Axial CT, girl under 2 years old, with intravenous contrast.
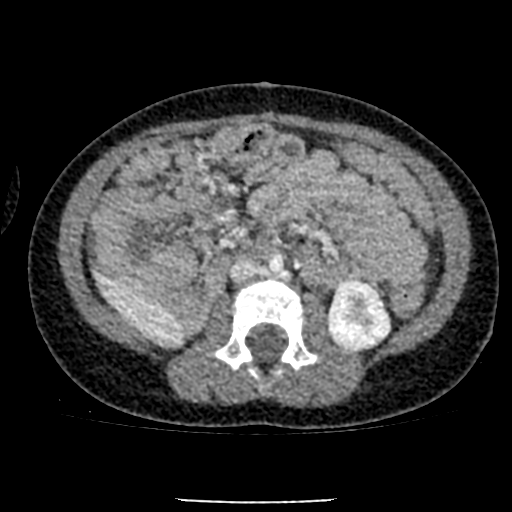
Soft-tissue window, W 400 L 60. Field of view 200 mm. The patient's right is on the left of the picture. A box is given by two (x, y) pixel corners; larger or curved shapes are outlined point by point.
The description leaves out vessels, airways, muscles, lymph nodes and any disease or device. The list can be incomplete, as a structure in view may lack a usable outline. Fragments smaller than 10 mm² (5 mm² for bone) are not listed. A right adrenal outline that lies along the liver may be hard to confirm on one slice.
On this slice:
| Organ or tissue | Where |
|---|---|
| Small intestine | outline (283, 132) (300, 136) (306, 153) (314, 147) (331, 151) (341, 166) (374, 181) (395, 200) (427, 241) (427, 267) (422, 281) (394, 287) (384, 295) (373, 284) (347, 276) (335, 286) (329, 297) (321, 298) (303, 283) (298, 260) (292, 252) (275, 251) (263, 261) (238, 257) (228, 268) (223, 289) (211, 305) (204, 327) (196, 335) (188, 337) (181, 321) (160, 302) (87, 262) (86, 217) (105, 188) (147, 183) (168, 170) (178, 154) (193, 151) (210, 153) (240, 178) (272, 153) |
| Liver | outline (93, 268) (138, 291) (165, 309) (183, 329) (184, 339) (182, 344) (175, 348) (162, 347) (147, 338) (124, 319) (110, 305) (98, 287) (91, 273) |
| Large intestine | outline (252, 121) (273, 123) (278, 135) (269, 153) (241, 175) (210, 151) (196, 149) (177, 153) (169, 167) (141, 183) (116, 183) (112, 178) (113, 171) (124, 159) (144, 147) (179, 137) (207, 139) (226, 124); outline (336, 138) (357, 140) (401, 161) (420, 181) (431, 199) (437, 217) (435, 234) (428, 236) (423, 233) (403, 205) (383, 184) (347, 164) (332, 145); (389, 284)-(426, 320) |
| Spinal canal | (248, 324)-(286, 362) |
| Left kidney | outline (346, 279) (358, 280) (376, 291) (391, 325) (385, 338) (366, 350) (353, 351) (339, 346) (329, 330) (330, 306) (336, 289) |
| Skeleton | outline (266, 281) (282, 284) (297, 295) (301, 306) (301, 338) (305, 348) (315, 356) (313, 362) (297, 368) (286, 362) (282, 357) (289, 343) (288, 335) (281, 326) (267, 321) (252, 326) (245, 335) (244, 342) (250, 353) (248, 361) (233, 367) (218, 357) (217, 352) (228, 343) (232, 335) (237, 296) (248, 286) |
| Outer skin contour | outline (248, 82) (315, 88) (377, 106) (400, 118) (441, 148) (477, 189) (491, 219) (497, 247) (495, 319) (489, 339) (475, 363) (457, 384) (433, 402) (393, 418) (340, 432) (311, 433) (261, 426) (173, 425) (135, 417) (101, 403) (79, 387) (49, 351) (32, 309) (27, 259) (34, 215) (56, 178) (86, 145) (130, 114) (191, 90) |